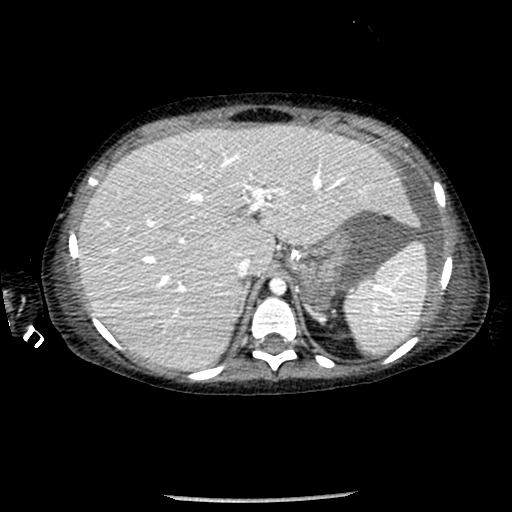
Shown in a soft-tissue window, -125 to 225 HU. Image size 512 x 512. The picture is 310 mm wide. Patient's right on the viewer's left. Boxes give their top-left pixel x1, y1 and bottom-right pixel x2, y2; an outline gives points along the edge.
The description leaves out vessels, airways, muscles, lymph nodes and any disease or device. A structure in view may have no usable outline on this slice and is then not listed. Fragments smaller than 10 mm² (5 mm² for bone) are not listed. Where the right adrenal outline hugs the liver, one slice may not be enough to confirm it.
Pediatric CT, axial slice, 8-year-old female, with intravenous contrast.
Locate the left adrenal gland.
At x1=303 y1=304 x2=328 y2=324.
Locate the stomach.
Outline [346, 229, 349, 230, 349, 238, 345, 262, 338, 283, 334, 287, 324, 290, 307, 288, 286, 264, 285, 260, 287, 256, 325, 242]; 8.7 cm².
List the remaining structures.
Spinal canal: x1=262 y1=333 x2=285 y2=353
Liver: outline [259, 125, 293, 125, 324, 130, 379, 152, 394, 167, 420, 226, 409, 225, 380, 211, 362, 209, 319, 241, 296, 244, 280, 238, 267, 268, 243, 279, 231, 333, 217, 359, 189, 370, 153, 363, 122, 344, 101, 320, 88, 298, 77, 251, 85, 210, 112, 168, 122, 158, 148, 144, 194, 130, 231, 130]; 178.1 cm²
Spleen: outline [415, 240, 423, 243, 427, 259, 426, 293, 421, 312, 413, 328, 397, 345, 385, 353, 369, 355, 356, 342, 343, 304, 354, 288]; 22.9 cm²
Right adrenal gland: outline [248, 277, 250, 277, 251, 284, 244, 302, 241, 316, 239, 320, 237, 320, 243, 288]
Bones: x1=69 y1=234 x2=77 y2=257; outline [94, 318, 111, 334, 119, 347, 115, 346, 108, 341, 98, 331, 93, 322]; x1=189 y1=366 x2=222 y2=380; x1=252 y1=299 x2=296 y2=340; outline [290, 349, 295, 353, 296, 356, 293, 359, 286, 359, 282, 361, 275, 369, 273, 369, 264, 359, 256, 358, 253, 355, 254, 351, 261, 351, 275, 356]; x1=316 y1=356 x2=333 y2=367; outline [412, 338, 416, 338, 417, 340, 405, 353, 394, 360, 385, 363, 387, 358, 399, 347]; x1=434 y1=183 x2=445 y2=206; x1=441 y1=258 x2=452 y2=288
Skin surface: outline [245, 92, 301, 92, 351, 98, 379, 106, 406, 123, 436, 158, 467, 214, 485, 259, 491, 295, 501, 311, 497, 326, 479, 333, 442, 359, 379, 381, 284, 395, 200, 395, 172, 391, 125, 377, 83, 359, 48, 323, 43, 323, 29, 337, 18, 336, 10, 325, 1, 299, 1, 270, 34, 272, 39, 267, 46, 241, 68, 190, 102, 144, 126, 122, 152, 108, 194, 96]